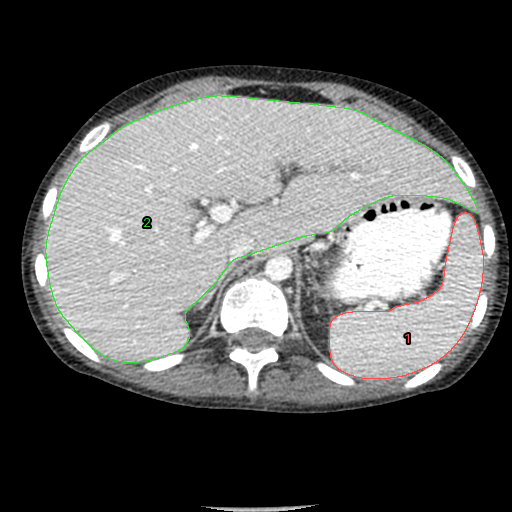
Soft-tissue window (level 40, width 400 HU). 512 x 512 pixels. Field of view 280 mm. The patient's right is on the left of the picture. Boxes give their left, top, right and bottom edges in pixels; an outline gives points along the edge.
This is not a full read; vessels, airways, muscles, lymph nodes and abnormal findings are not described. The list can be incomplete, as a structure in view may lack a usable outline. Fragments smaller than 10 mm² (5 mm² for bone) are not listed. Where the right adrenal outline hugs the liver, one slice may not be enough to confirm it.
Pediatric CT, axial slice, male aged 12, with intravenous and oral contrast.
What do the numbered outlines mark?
1: spleen
2: liver
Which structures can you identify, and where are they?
- Liver: outline (216, 95) (344, 107) (362, 112) (441, 156) (467, 188) (477, 211) (442, 197) (385, 197) (350, 215) (329, 232) (299, 237) (234, 259) (186, 311) (189, 338) (182, 349) (139, 362) (121, 362) (104, 357) (62, 316) (52, 296) (45, 248) (60, 192) (80, 159) (121, 127) (163, 108)
- Spinal canal: left=241, top=328, right=266, bottom=351
- Stomach: outline (420, 197) (440, 200) (452, 214) (445, 251) (431, 283) (420, 293) (403, 300) (374, 300) (356, 305) (333, 300) (327, 290) (327, 275) (341, 255) (338, 240) (348, 223) (362, 212) (387, 201)
- Spleen: outline (464, 212) (473, 217) (477, 227) (483, 273) (475, 309) (457, 343) (431, 365) (402, 376) (361, 378) (338, 369) (329, 351) (331, 320) (345, 312) (388, 311) (395, 306) (422, 300) (436, 291) (443, 280) (454, 222)
- Bones: left=35, top=254, right=47, bottom=285; left=42, top=188, right=56, bottom=216; outline (66, 328) (76, 333) (92, 349) (98, 359) (97, 361) (85, 355) (72, 344) (67, 338) (64, 331); outline (105, 124) (108, 125) (108, 129) (101, 140) (90, 149) (81, 151) (80, 146) (86, 136) (95, 128); outline (176, 354) (181, 356) (179, 362) (168, 368) (162, 370) (149, 370) (145, 366) (147, 363) (151, 361); outline (250, 278) (265, 280) (273, 284) (283, 295) (288, 316) (286, 327) (280, 335) (275, 335) (259, 326) (244, 327) (236, 332) (229, 332) (224, 327) (220, 314) (225, 296) (235, 284); outline (237, 348) (245, 349) (251, 354) (256, 354) (264, 349) (273, 348) (277, 355) (277, 359) (275, 361) (269, 361) (260, 368) (257, 373) (255, 387) (253, 389) (250, 389) (247, 368) (243, 364) (233, 360) (229, 356); outline (321, 364) (324, 364) (346, 375) (351, 379) (352, 383) (349, 385) (344, 385) (331, 380) (325, 376) (320, 370) (319, 366); outline (434, 364) (438, 364) (440, 368) (431, 378) (413, 387) (406, 386) (406, 384) (417, 374); outline (454, 157) (461, 159) (470, 169) (474, 179) (473, 186) (468, 185) (456, 171) (453, 163); left=471, top=295, right=487, bottom=326; left=483, top=226, right=494, bottom=256
- Skin surface: outline (232, 64) (323, 70) (382, 84) (427, 106) (468, 148) (495, 195) (510, 234) (510, 295) (491, 340) (459, 380) (436, 391) (345, 411) (280, 413) (212, 409) (178, 405) (122, 389) (76, 371) (48, 346) (28, 308) (22, 283) (21, 256) (28, 212) (49, 167) (78, 129) (100, 107) (124, 90) (168, 72)